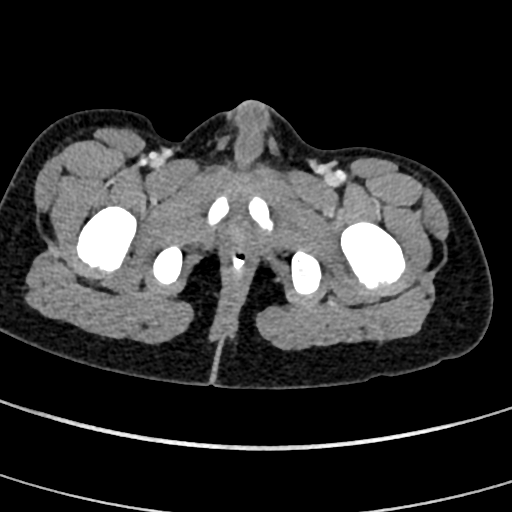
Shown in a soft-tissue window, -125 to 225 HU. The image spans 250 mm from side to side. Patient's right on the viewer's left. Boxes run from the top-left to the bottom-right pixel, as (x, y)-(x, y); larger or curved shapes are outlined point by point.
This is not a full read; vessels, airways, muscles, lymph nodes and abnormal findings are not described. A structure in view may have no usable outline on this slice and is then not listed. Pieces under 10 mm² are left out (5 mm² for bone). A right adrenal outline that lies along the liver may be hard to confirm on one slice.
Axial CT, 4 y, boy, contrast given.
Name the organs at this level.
Upper right femur, rectum and upper left femur.
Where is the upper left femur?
Outline (360, 223) (369, 224) (386, 233) (397, 243) (401, 252) (403, 268) (400, 275) (394, 281) (378, 288) (367, 286) (358, 277) (348, 262) (342, 247) (341, 241) (345, 232).
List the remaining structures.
Upper right femur: outline (111, 206) (121, 208) (131, 214) (136, 221) (136, 228) (120, 261) (112, 267) (107, 267) (88, 261) (81, 256) (78, 251) (78, 241) (87, 222) (101, 210)
Rectum: (232, 248)-(248, 267)
Remaining bones: outline (173, 246) (178, 248) (181, 253) (181, 267) (176, 279) (168, 284) (165, 284) (159, 281) (154, 275) (153, 265) (156, 258) (161, 252); (208, 197)-(228, 224); outline (255, 197) (258, 197) (263, 200) (267, 206) (268, 217) (272, 223) (270, 230) (262, 227) (252, 217) (250, 213) (249, 204); outline (298, 251) (310, 255) (316, 260) (319, 266) (320, 279) (318, 286) (314, 291) (309, 294) (302, 294) (298, 292) (293, 284) (291, 269) (292, 258)
Body surface (skin): outline (249, 101) (274, 109) (304, 139) (316, 146) (365, 147) (394, 152) (428, 166) (452, 187) (475, 227) (492, 283) (489, 323) (472, 349) (421, 371) (382, 377) (355, 387) (261, 393) (175, 387) (113, 376) (55, 359) (1, 336) (1, 190) (27, 149) (48, 126) (83, 110) (121, 109) (140, 114) (163, 134) (177, 137) (215, 114)